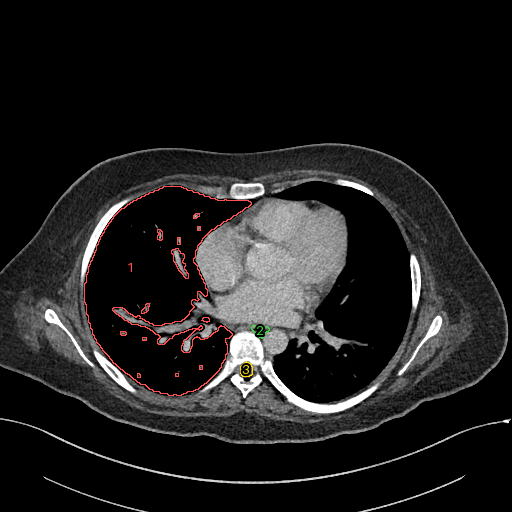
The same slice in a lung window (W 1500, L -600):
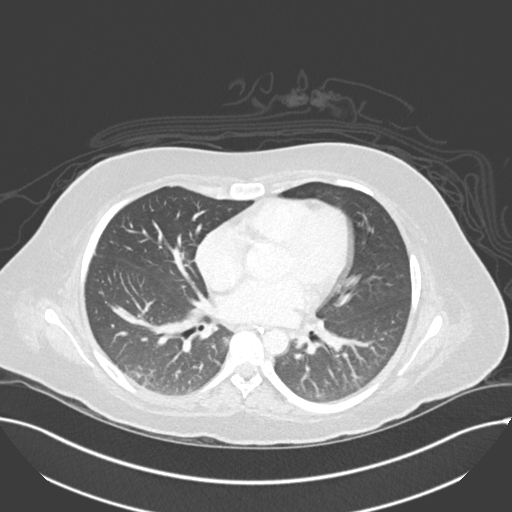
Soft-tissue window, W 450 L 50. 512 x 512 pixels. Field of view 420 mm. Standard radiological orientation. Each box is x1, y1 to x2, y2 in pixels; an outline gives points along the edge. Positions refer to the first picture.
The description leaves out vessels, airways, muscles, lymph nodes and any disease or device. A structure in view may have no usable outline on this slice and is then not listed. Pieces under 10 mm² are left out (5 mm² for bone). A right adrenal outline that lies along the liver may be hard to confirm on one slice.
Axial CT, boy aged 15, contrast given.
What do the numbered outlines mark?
1: right lung
2: esophagus
3: spinal canal
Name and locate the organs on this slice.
[{"structure": "spinal canal", "location": ["outline [246, 361, 250, 363, 252, 366, 252, 374, 249, 376, 242, 376, 240, 373, 240, 366]"]},
{"structure": "right lung", "location": ["outline [163, 186, 181, 186, 218, 200, 251, 202, 212, 229, 197, 246, 193, 261, 205, 283, 207, 295, 197, 292, 199, 299, 191, 301, 194, 307, 184, 319, 153, 325, 121, 307, 112, 309, 132, 324, 145, 326, 158, 334, 159, 344, 174, 334, 201, 325, 201, 329, 196, 329, 183, 341, 181, 349, 184, 352, 190, 350, 194, 337, 206, 338, 220, 325, 232, 333, 225, 339, 227, 353, 219, 370, 198, 389, 181, 395, 153, 391, 113, 363, 92, 334, 84, 302, 88, 266, 108, 223, 121, 208] with a hole [176, 248, 184, 255, 182, 262, 187, 278, 173, 260, 171, 251]", "x1=201 y1=317 x2=209 y2=322"]},
{"structure": "left lung", "location": ["outline [307, 182, 346, 186, 374, 198, 397, 226, 409, 256, 411, 307, 397, 348, 368, 383, 331, 401, 310, 401, 301, 397, 274, 370, 275, 357, 283, 354, 292, 341, 308, 354, 314, 353, 321, 342, 336, 351, 344, 344, 352, 347, 355, 344, 367, 345, 331, 333, 316, 316, 319, 306, 340, 285, 338, 278, 348, 261, 350, 237, 346, 217, 339, 209, 317, 199, 286, 199, 280, 196, 285, 190] with a hole [346, 294, 348, 298, 340, 304, 341, 298]"]},
{"structure": "heart", "location": ["outline [267, 197, 287, 201, 318, 200, 340, 211, 346, 223, 347, 246, 343, 268, 316, 306, 314, 319, 298, 328, 226, 321, 214, 306, 196, 260, 200, 245, 211, 232]"]},
{"structure": "esophagus", "location": ["outline [252, 325, 266, 326, 269, 328, 269, 330, 261, 338, 251, 329]"]},
{"structure": "bones", "location": ["outline [48, 309, 52, 310, 56, 314, 58, 319, 75, 340, 85, 357, 92, 365, 88, 363, 80, 355, 72, 339, 64, 329, 56, 323, 52, 323, 46, 320, 45, 312]", "outline [123, 201, 126, 201, 110, 217, 99, 234, 82, 275, 82, 260, 96, 226, 103, 216, 113, 206]", "outline [95, 351, 105, 358, 121, 373, 125, 380, 133, 389, 133, 391, 120, 385, 102, 367, 96, 358, 94, 353]", "outline [242, 332, 252, 333, 259, 340, 263, 351, 262, 361, 264, 363, 266, 361, 270, 362, 279, 380, 292, 393, 307, 402, 319, 405, 335, 405, 354, 398, 374, 386, 375, 388, 366, 397, 344, 409, 333, 412, 314, 412, 304, 409, 290, 401, 272, 383, 262, 370, 260, 364, 253, 364, 248, 360, 237, 364, 215, 385, 205, 388, 221, 374, 227, 362, 232, 360, 233, 356, 230, 352, 232, 339]", "outline [234, 184, 260, 184, 262, 186, 263, 192, 253, 197, 233, 197, 231, 191, 232, 186]", "outline [235, 374, 242, 378, 242, 381, 240, 382, 241, 384, 251, 384, 252, 382, 250, 380, 256, 375, 259, 375, 261, 380, 244, 397, 241, 390, 231, 380, 231, 378]", "outline [339, 181, 347, 181, 359, 184, 367, 188, 371, 193, 367, 193, 351, 185, 342, 184]", "outline [437, 316, 441, 318, 441, 324, 438, 331, 432, 336, 430, 336, 418, 348, 413, 357, 413, 361, 410, 361, 406, 368, 400, 373, 399, 372, 410, 361, 417, 347, 425, 337, 433, 320]", "outline [412, 256, 415, 258, 417, 262, 420, 273, 419, 296, 415, 306, 413, 304, 412, 298]"]},
{"structure": "skin surface", "location": ["outline [329, 142, 382, 152, 420, 174, 441, 197, 483, 265, 503, 303, 509, 323, 509, 339, 497, 364, 476, 383, 425, 401, 403, 415, 358, 433, 304, 443, 230, 443, 207, 435, 181, 437, 156, 433, 114, 421, 35, 379, 0, 366, 0, 270, 31, 240, 66, 190, 93, 166, 109, 158, 151, 148, 254, 153]"]}]